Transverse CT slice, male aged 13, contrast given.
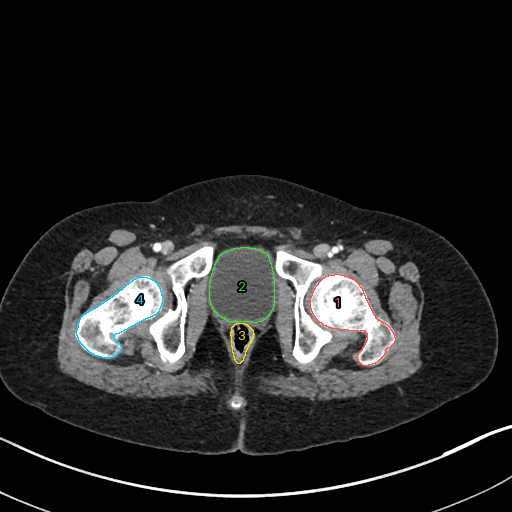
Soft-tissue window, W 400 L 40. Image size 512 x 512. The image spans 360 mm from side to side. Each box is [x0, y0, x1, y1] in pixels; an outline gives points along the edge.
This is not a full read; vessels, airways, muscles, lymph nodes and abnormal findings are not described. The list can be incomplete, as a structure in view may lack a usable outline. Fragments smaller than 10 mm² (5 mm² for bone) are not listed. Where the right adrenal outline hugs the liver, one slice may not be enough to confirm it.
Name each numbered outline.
1: upper left femur
2: bladder
3: rectum
4: upper right femur
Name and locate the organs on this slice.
Upper right femur: outline 137,277 150,278 159,286 162,295 159,311 113,336 121,346 115,356 107,358 94,355 80,343 76,335 80,317; area 18.8 cm²
Bladder: outline 240,247 255,248 267,253 271,263 274,304 270,314 262,321 228,321 219,316 210,304 209,282 218,256 227,250; area 21.2 cm²
Rectum: [230, 323, 254, 363]; area 3.4 cm²
Upper left femur: outline 334,274 354,279 362,288 375,316 387,324 394,334 393,345 388,347 384,355 375,363 362,365 357,359 357,354 367,339 367,334 363,330 328,327 319,322 311,311 310,297 315,286 325,276; area 19.4 cm²
Remaining bones: [114, 334, 121, 340]; outline 206,246 212,249 209,271 200,277 189,278 182,287 187,304 183,324 184,352 173,362 167,359 164,361 150,332 150,326 169,310 175,310 177,307 178,299 170,280 170,270 177,262; [232, 403, 239, 406]; outline 279,251 318,264 321,267 321,274 309,283 303,295 303,308 311,320 321,329 329,332 331,337 319,349 317,354 305,363 298,361 293,354 296,341 294,306 297,289 290,279 282,277 276,270 276,259
Body surface (skin): outline 240,174 279,178 360,208 400,216 429,228 447,240 474,271 495,317 497,352 488,375 467,393 387,431 269,457 237,452 187,455 114,441 53,419 21,401 1,383 1,293 25,255 46,231 64,218 87,208 115,202 143,203 190,184